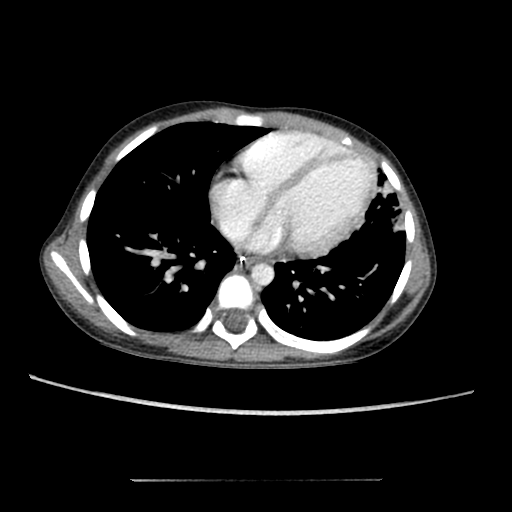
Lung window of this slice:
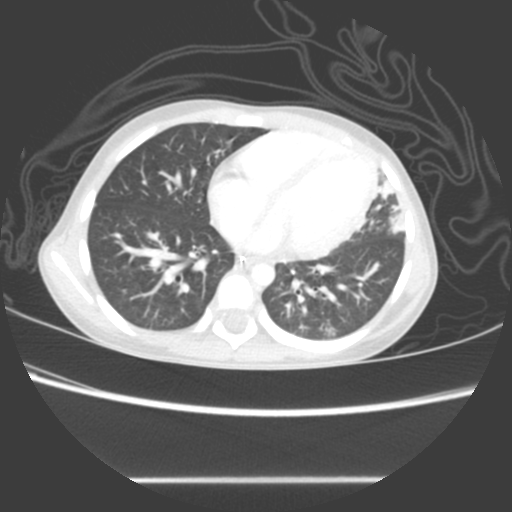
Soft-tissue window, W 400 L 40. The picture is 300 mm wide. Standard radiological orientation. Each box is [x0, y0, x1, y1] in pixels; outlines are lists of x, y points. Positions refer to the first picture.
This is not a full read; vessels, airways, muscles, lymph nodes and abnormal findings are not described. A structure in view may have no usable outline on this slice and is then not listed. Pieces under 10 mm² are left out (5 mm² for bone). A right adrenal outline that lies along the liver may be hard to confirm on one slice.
CT, axial slice, 7-year-old boy, IV contrast given.
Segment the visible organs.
Spinal canal: [222, 309, 248, 331]. Right lung: outline 187,122 255,126 263,132 220,163 207,190 209,223 234,253 233,266 219,281 212,299 196,322 183,329 155,331 127,321 100,290 90,262 88,222 96,195 114,167 152,136 with a hole 126,246 136,249 165,246 178,258 163,260 154,269 149,265 148,256 132,254 125,249 with a hole 202,257 207,261 206,266 203,270 195,270 193,264 with a hole 177,263 183,267 171,283 165,283 161,279 163,272 with a hole 181,282 188,285 186,292 179,291. The left lung is at outline 378,195 383,198 394,195 397,204 393,207 395,214 391,218 391,227 394,232 405,234 403,265 380,310 360,328 333,339 308,339 277,325 261,298 263,290 274,279 275,265 326,256 360,229 366,221 370,204 with a hole 318,264 327,265 330,269 322,274 316,267 with a hole 294,279 301,282 295,290 291,286 with a hole 322,286 333,294 333,300 319,289. Heart at outline 287,129 318,134 375,162 375,189 361,221 347,238 312,258 260,256 234,247 212,221 209,194 217,175 258,139. Esophagus: [236, 253, 255, 270]. The bones are at outline 52,252 57,253 63,259 72,275 90,296 92,300 91,302 83,296 70,278 55,263 52,258; [79, 240, 89, 273]; [80, 191, 94, 220]; outline 98,296 101,297 120,316 126,325 133,332 133,334 123,331 108,318 98,303; outline 154,127 154,131 149,136 123,156 118,159 117,158 119,153 131,141 145,131; [197, 309, 211, 330]; outline 251,319 253,320 256,327 255,333 234,349 227,340 216,334 213,330 214,324 217,321 219,321 227,333 234,335 242,334 245,331; [219, 276, 252, 307]; [236, 115, 261, 125]; outline 263,309 269,319 278,328 305,340 318,342 334,341 345,338 362,330 367,331 357,341 337,351 325,353 312,352 286,345 273,337 259,320 260,312; [382, 162, 400, 189]; outline 409,261 411,263 411,267 408,278 399,295 394,301 392,301 396,284 404,266; [404, 211, 414, 241]. Skin surface: outline 198,100 246,106 290,106 326,112 368,131 393,153 423,208 436,264 435,282 425,305 396,340 369,357 340,365 291,369 212,367 152,359 113,349 92,339 63,312 42,275 40,253 86,170 108,140 129,122 164,106.